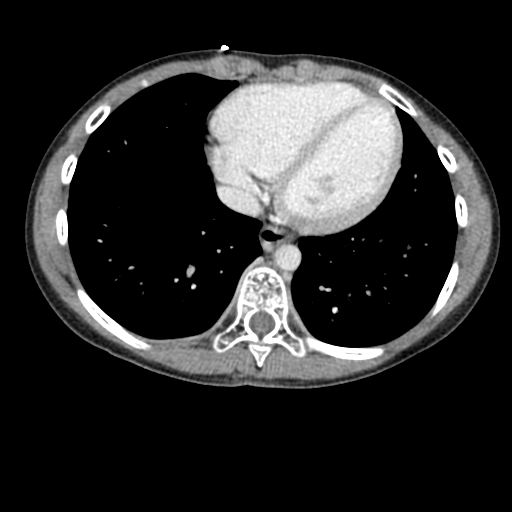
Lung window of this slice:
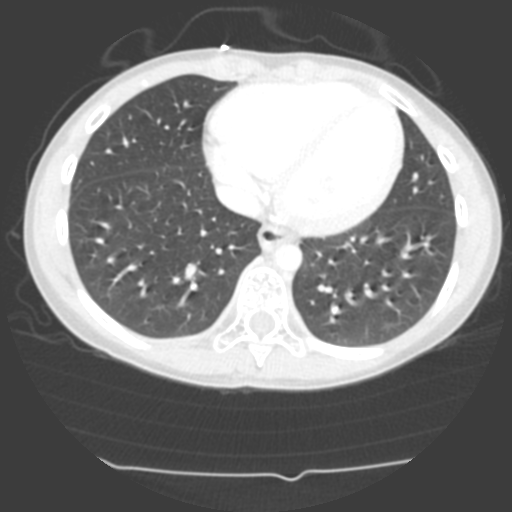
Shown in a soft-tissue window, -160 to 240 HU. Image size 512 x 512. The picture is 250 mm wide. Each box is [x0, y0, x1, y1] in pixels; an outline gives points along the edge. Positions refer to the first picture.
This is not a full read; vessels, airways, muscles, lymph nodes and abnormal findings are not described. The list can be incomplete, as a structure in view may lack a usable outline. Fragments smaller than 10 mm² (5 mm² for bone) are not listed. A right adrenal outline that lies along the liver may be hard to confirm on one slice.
Axial CT, girl, 7 years old, with intravenous and oral contrast.
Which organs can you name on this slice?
Vertebral canal, right lung, left lung, heart and esophagus.
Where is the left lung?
Outline 398,110 405,112 417,124 435,149 449,178 457,224 451,265 429,310 402,334 369,346 348,347 328,343 308,330 292,299 292,279 302,261 298,245 301,238 328,236 354,226 383,201 402,163 404,136.
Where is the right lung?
Outline 182,73 200,73 237,82 236,87 209,113 205,156 219,199 232,210 259,220 276,237 261,244 261,254 242,272 230,302 211,327 196,335 152,339 118,323 81,284 68,246 68,192 78,157 88,137 111,112 138,91.
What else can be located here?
- Vertebral canal: [249, 312, 274, 334]
- Heart: outline 314,81 343,82 381,97 393,109 401,136 399,164 378,203 349,227 325,234 297,231 241,205 225,189 211,165 205,146 205,131 212,111 223,98 241,86
- Esophagus: [260, 226, 286, 248]
- Bone: [55, 210, 67, 243]; [61, 155, 76, 182]; outline 80,291 82,291 125,332 145,343 147,347 135,347 125,342 101,325 90,314 80,301 78,296 78,292; [86, 106, 109, 132]; outline 262,267 275,273 282,280 287,299 285,320 292,334 303,342 305,350 301,356 294,355 280,343 268,343 263,340 275,327 273,316 263,308 254,312 248,322 249,328 257,337 255,341 243,339 226,350 220,349 217,345 238,315 238,298 246,275 250,271; [250, 345, 270, 365]; outline 308,339 332,346 366,349 375,348 381,351 379,354 366,359 343,359 330,355 323,350 311,348 308,344; [379, 84, 415, 114]; outline 454,264 456,264 458,270 455,283 449,297 443,306 437,312 434,313 433,312 437,305 440,292; [438, 146, 457, 171]; [456, 196, 467, 225]
- Body surface (skin): outline 216,48 273,54 318,54 367,64 410,86 462,133 483,164 493,187 499,212 500,240 495,265 483,292 467,316 448,335 393,367 347,383 302,389 229,387 183,381 134,365 82,339 58,317 36,283 25,246 28,196 48,147 66,122 95,93 125,72 165,56